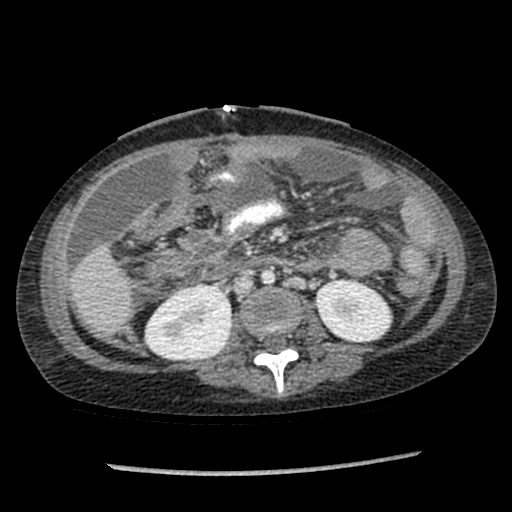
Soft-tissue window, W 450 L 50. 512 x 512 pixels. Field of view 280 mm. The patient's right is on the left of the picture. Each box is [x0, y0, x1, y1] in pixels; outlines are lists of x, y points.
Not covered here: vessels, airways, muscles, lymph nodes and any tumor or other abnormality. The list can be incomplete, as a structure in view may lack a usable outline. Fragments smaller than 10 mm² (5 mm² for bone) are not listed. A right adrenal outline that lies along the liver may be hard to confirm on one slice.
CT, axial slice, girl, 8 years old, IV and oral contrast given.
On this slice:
[{"structure": "liver", "location": ["outline 106,242 109,243 113,259 127,278 132,293 132,307 127,321 118,331 111,334 95,330 84,320 69,286 76,265"]},
{"structure": "right kidney", "location": ["outline 199,284 215,286 224,294 231,311 228,339 216,354 201,359 172,360 157,355 144,341 147,322 170,296"]},
{"structure": "duodenum", "location": ["outline 256,255 275,256 294,260 307,258 312,262 315,270 311,273 306,273 279,265 260,265 233,271 213,278 210,278 206,275 206,270 219,262 236,257"]},
{"structure": "left kidney", "location": ["outline 336,280 350,280 365,286 385,301 392,317 389,330 384,335 370,341 352,341 336,335 325,325 318,312 316,295 322,286"]},
{"structure": "bones", "location": ["outline 286,349 291,349 295,351 298,356 296,359 288,361 284,366 282,373 283,389 279,392 276,384 276,379 271,369 264,364 258,365 255,363 254,359 261,353 276,355"]},
{"structure": "skin surface", "location": ["outline 230,105 282,106 342,121 396,146 440,177 472,214 493,263 495,313 481,344 447,372 404,393 359,405 284,415 191,417 142,413 83,403 53,388 28,355 16,316 20,262 38,218 78,168 126,132 179,112"]}]